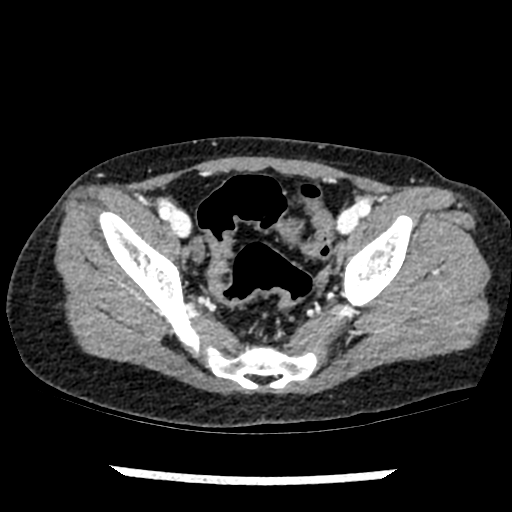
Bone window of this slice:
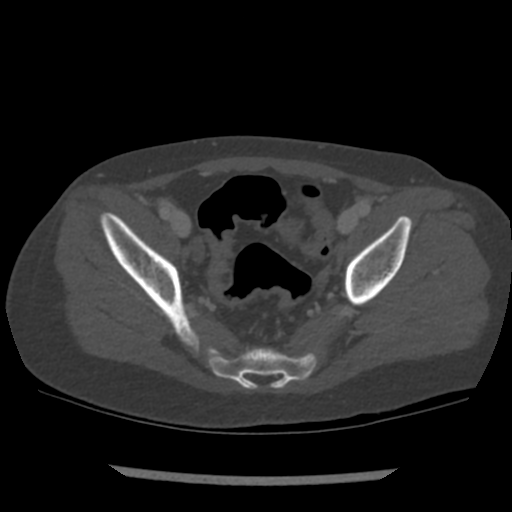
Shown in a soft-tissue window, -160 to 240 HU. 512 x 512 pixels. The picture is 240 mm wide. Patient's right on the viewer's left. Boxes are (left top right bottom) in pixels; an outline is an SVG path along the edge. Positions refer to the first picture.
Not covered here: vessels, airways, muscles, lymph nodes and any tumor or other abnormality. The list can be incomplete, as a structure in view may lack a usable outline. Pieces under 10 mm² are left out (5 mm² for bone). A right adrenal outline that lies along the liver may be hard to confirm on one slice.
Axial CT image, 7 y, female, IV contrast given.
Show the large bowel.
Outline M237 172L271 174L281 182L289 198L288 214L306 221L302 235L304 240L312 235L314 226L303 206H292L291 200L299 183H317L325 206L334 217L330 254L322 260L307 259L298 245L285 241L275 229L263 233L252 224L242 222L235 232L232 253L244 242L260 238L315 276L312 293L287 312L280 310L276 293L238 308L225 307L217 301L208 285L206 269L210 252L206 237L196 225L194 211L210 191Z; area 29.2 cm².
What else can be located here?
- Bone: outline M104 212H111L121 218L141 239L176 267L185 312L190 326L198 336L197 351L181 340L160 309L117 262L101 227L100 215Z; outline M210 347L214 348L227 360L236 359L246 351L254 348H265L288 357H299L312 353L315 356L316 363L305 379L291 380L281 388L270 386L271 383L283 377L281 373L266 375L245 373L243 376L257 385L256 388H245L236 381L217 376L213 372L208 362L207 349Z; outline M401 215H406L412 221L401 266L390 282L376 296L361 305L352 304L343 294L345 292L346 266L358 252L386 231Z
- Body surface (skin): outline M227 136L298 139L401 154L473 186L489 197L510 218V301L491 353L477 379L461 390L380 413L302 424L217 428L165 423L107 409L66 394L36 376L20 353L6 310V293L14 266L36 226L77 178L106 160L154 146Z